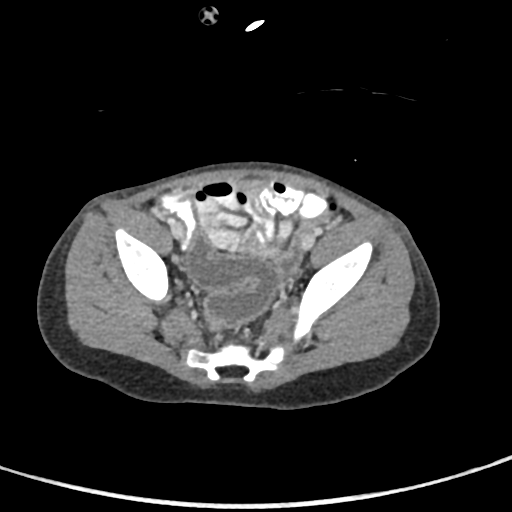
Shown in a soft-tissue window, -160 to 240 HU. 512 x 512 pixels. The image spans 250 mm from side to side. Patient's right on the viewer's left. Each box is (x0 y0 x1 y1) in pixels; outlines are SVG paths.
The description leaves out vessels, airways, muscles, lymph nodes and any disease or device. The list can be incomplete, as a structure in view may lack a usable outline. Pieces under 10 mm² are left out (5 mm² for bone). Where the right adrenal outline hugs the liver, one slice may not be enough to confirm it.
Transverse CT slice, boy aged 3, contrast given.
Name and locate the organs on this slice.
- Small intestine: outline M258 178L277 180L315 192L325 200L326 207L318 215L301 219L293 229L286 250L274 259H268L230 253L216 247L204 229L198 206L192 202L190 210L196 224L186 249H181L185 228L176 217L158 206L160 195L215 180Z; about 21.1 cm² on this slice
- Large intestine: outline M335 199L339 210L330 220L311 226L303 234L304 254L297 269L289 274L279 271L281 278L275 295L263 314L230 327H217L205 320L204 299L207 293L194 284L187 268L188 248L198 225L192 213L193 204L208 239L219 252L262 258L278 270L277 259L288 249L298 224L322 214L328 203Z; about 16.9 cm² on this slice
- Skeleton: (116 230 167 299); outline M229 346L244 348L247 354L254 360L265 359L276 348L281 349L283 353L281 359L274 368L265 369L258 372L251 380L246 379L249 369L245 365L237 363L219 365L215 368L217 377L212 379L209 377L205 369L192 366L188 363V356L192 351L202 354H215Z; outline M364 243L371 246V252L360 277L337 301L313 321L306 333L296 337L295 331L302 297L311 279L322 268Z
- Outer skin contour: outline M248 160L289 164L320 174L378 204L405 225L429 269L439 300V323L429 348L410 367L377 389L344 401L301 409L146 401L81 375L61 363L48 348L40 331L36 300L48 256L72 219L91 200L107 192L200 166Z